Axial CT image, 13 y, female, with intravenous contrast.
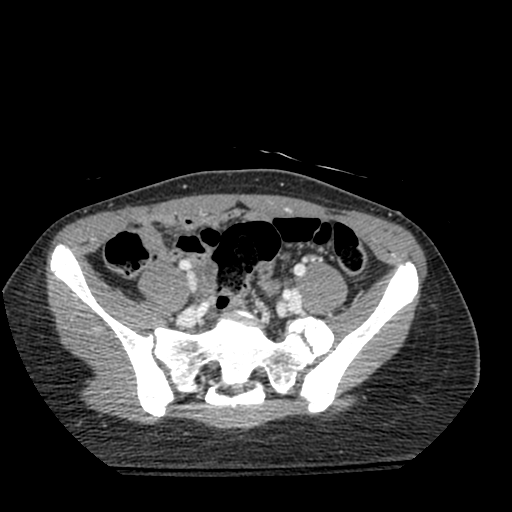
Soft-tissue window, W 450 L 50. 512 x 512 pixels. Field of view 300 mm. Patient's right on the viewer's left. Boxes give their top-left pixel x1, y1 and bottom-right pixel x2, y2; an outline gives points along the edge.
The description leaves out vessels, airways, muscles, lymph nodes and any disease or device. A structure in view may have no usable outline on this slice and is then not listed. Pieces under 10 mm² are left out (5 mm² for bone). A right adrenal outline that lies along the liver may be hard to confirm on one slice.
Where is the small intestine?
Outline [235, 208, 323, 217, 331, 226, 330, 247, 316, 245, 286, 248, 282, 235, 269, 219, 236, 216, 222, 225, 219, 240, 209, 252, 208, 259, 196, 267, 189, 257, 182, 257, 175, 263, 158, 261, 158, 254, 150, 248, 142, 234, 125, 225, 130, 220, 155, 215, 210, 216] with a hole [156, 219, 188, 230, 202, 222, 211, 225, 197, 235, 178, 234, 176, 244, 168, 251, 150, 224].
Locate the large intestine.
Outline [123, 230, 130, 230, 139, 234, 147, 247, 157, 255, 157, 259, 148, 265, 134, 279, 125, 278, 109, 271, 102, 256, 102, 248, 106, 241]; outline [249, 220, 268, 221, 278, 231, 282, 248, 291, 253, 288, 261, 277, 257, 274, 262, 272, 274, 274, 278, 280, 277, 281, 292, 276, 297, 264, 293, 255, 272, 251, 277, 252, 289, 245, 298, 247, 309, 229, 309, 221, 312, 214, 320, 209, 320, 206, 316, 215, 300, 213, 286, 218, 272, 210, 254, 226, 228]; outline [336, 222, 342, 223, 351, 228, 358, 236, 365, 250, 365, 267, 356, 276, 353, 277, 347, 274, 341, 267, 335, 255, 332, 238, 333, 225].
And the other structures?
Gonad (ovary): x1=203 y1=262 x2=216 y2=277
Bones: outline [60, 244, 73, 254, 91, 294, 103, 310, 137, 334, 144, 337, 152, 335, 154, 344, 157, 327, 200, 334, 213, 329, 222, 318, 251, 322, 269, 340, 279, 343, 285, 339, 288, 326, 293, 321, 311, 316, 331, 330, 334, 339, 329, 349, 332, 351, 372, 314, 401, 264, 409, 262, 415, 267, 418, 289, 413, 299, 398, 310, 350, 362, 337, 385, 333, 401, 321, 411, 311, 412, 309, 402, 300, 392, 305, 376, 330, 351, 297, 369, 294, 383, 284, 393, 272, 386, 263, 366, 256, 366, 241, 385, 227, 384, 222, 380, 222, 368, 216, 359, 197, 368, 192, 380, 195, 390, 181, 391, 172, 379, 171, 370, 154, 353, 154, 345, 152, 357, 173, 395, 165, 406, 164, 414, 155, 416, 140, 404, 135, 372, 120, 339, 107, 322, 73, 294, 75, 292, 51, 270, 51, 256]; outline [257, 383, 261, 385, 265, 395, 263, 402, 260, 404, 252, 404, 249, 406, 237, 404, 234, 407, 230, 405, 220, 407, 207, 406, 211, 405, 205, 400, 205, 395, 208, 389, 214, 385, 217, 385, 215, 388, 215, 392, 217, 394, 231, 398, 241, 393, 254, 389]
Skin surface: outline [237, 169, 298, 172, 392, 208, 424, 230, 453, 275, 475, 325, 479, 341, 479, 378, 445, 428, 397, 468, 251, 477, 127, 475, 97, 457, 66, 428, 29, 375, 10, 328, 3, 289, 14, 269, 52, 223, 89, 204, 167, 178, 206, 170]